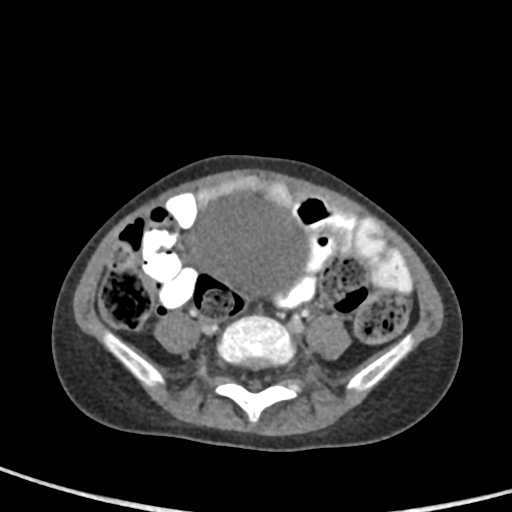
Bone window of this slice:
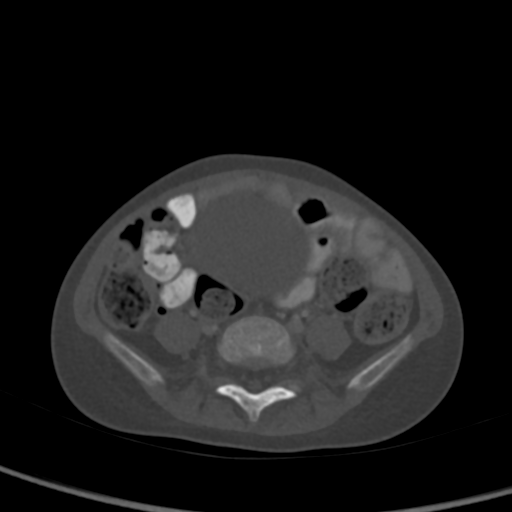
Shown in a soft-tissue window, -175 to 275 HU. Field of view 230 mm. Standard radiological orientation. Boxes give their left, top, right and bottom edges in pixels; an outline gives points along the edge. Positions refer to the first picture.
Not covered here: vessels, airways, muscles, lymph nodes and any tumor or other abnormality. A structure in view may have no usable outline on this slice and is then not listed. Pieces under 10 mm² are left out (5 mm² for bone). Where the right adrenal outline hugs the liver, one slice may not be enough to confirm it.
Axial CT image, 3-year-old female.
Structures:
The large intestine is at outline (136, 216) (145, 218) (139, 258) (140, 269) (149, 283) (153, 297) (167, 309) (167, 313) (163, 316) (153, 313) (137, 331) (120, 331) (101, 318) (96, 295) (105, 271) (106, 258) (116, 235); outline (202, 270) (211, 272) (246, 293) (250, 298) (248, 310) (234, 318) (217, 323) (208, 322) (200, 318) (194, 310) (191, 297) (196, 278); outline (336, 253) (350, 253) (360, 257) (367, 266) (373, 290) (400, 291) (412, 298) (409, 320) (398, 337) (384, 344) (363, 344) (356, 338) (351, 319) (336, 317) (322, 308) (318, 294) (320, 270) (325, 261). The small intestine is at outline (248, 175) (286, 182) (323, 196) (344, 210) (376, 218) (401, 253) (411, 274) (413, 291) (373, 287) (367, 262) (356, 253) (338, 251) (321, 264) (314, 299) (297, 311) (280, 311) (269, 299) (283, 290) (298, 273) (308, 250) (306, 237) (294, 217) (279, 204) (262, 195) (243, 192) (214, 201) (197, 216) (189, 246) (200, 268) (187, 303) (177, 309) (169, 309) (154, 295) (141, 266) (149, 209) (184, 192). Urinary bladder at outline (238, 195) (258, 196) (282, 209) (296, 223) (305, 242) (305, 254) (299, 268) (281, 289) (270, 295) (255, 293) (216, 273) (196, 256) (192, 248) (192, 234) (201, 215) (215, 203). Bones at outline (108, 335) (111, 335) (116, 338) (127, 348) (148, 363) (159, 374) (160, 379) (153, 383) (147, 383) (141, 379) (110, 348) (106, 341) (106, 337); outline (223, 384) (236, 384) (252, 393) (261, 392) (273, 386) (292, 388) (295, 393) (290, 398) (282, 399) (266, 406) (260, 412) (256, 419) (251, 419) (247, 412) (237, 402) (230, 397) (218, 392) (218, 387); outline (253, 317) (271, 320) (285, 330) (291, 349) (291, 354) (286, 360) (276, 361) (266, 356) (249, 355) (236, 361) (230, 361) (223, 356) (220, 347) (225, 332) (237, 322); outline (405, 338) (409, 338) (410, 340) (408, 349) (374, 383) (364, 388) (350, 386) (350, 381) (357, 374) (397, 346). Skin surface: outline (234, 154) (296, 160) (329, 172) (395, 218) (443, 271) (461, 313) (461, 354) (445, 394) (412, 426) (386, 439) (362, 445) (255, 451) (115, 429) (84, 413) (64, 390) (52, 354) (52, 321) (61, 286) (80, 251) (112, 216) (159, 179) (192, 162).